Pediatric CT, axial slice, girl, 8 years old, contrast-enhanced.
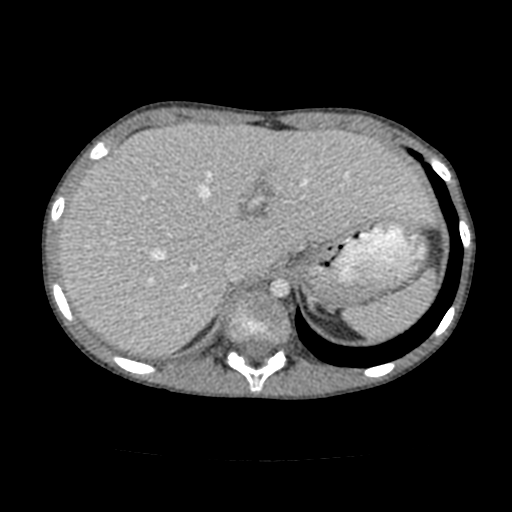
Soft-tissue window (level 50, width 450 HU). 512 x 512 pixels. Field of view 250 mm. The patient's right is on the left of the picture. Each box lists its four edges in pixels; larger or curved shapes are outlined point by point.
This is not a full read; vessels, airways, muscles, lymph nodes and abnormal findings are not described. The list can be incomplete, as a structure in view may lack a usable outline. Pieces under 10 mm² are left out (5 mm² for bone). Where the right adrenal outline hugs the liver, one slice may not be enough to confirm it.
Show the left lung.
Outline (426, 166) (443, 181) (457, 215) (457, 230) (463, 253) (459, 281) (451, 304) (437, 326) (418, 345) (399, 357) (366, 367) (335, 365) (322, 360) (300, 338) (296, 327) (298, 314) (313, 332) (331, 344) (346, 348) (371, 348) (389, 342) (409, 330) (436, 301) (448, 269) (450, 231).
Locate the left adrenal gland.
Outline (302, 282) (306, 284) (314, 295) (326, 307) (334, 312) (334, 315) (328, 313) (316, 304) (314, 305) (316, 311) (324, 316) (324, 319) (318, 319) (309, 310) (307, 306) (305, 292) (301, 284).
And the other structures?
Liver: outline (188, 121) (239, 123) (276, 131) (339, 128) (374, 138) (398, 155) (420, 179) (430, 198) (436, 221) (430, 224) (391, 212) (368, 214) (330, 235) (292, 248) (264, 273) (232, 283) (214, 315) (173, 354) (152, 358) (123, 351) (99, 337) (68, 298) (57, 269) (60, 225) (72, 194) (94, 164) (139, 132)
Spinal canal: left=242, top=336, right=272, bottom=361
Stomach: outline (378, 213) (405, 218) (424, 228) (430, 244) (426, 265) (413, 280) (379, 297) (345, 307) (327, 305) (301, 275) (296, 267) (297, 261) (314, 246)
Spleen: outline (430, 268) (436, 272) (435, 294) (432, 302) (413, 323) (396, 335) (375, 341) (354, 330) (343, 319) (341, 313) (344, 310) (352, 306) (368, 304) (397, 292) (415, 282)
Bones: left=51, top=198, right=64, bottom=220; left=53, top=285, right=72, bottom=319; left=90, top=143, right=107, bottom=159; left=114, top=357, right=153, bottom=374; outline (232, 352) (241, 357) (244, 360) (245, 365) (254, 370) (261, 369) (266, 366) (267, 361) (278, 352) (283, 353) (285, 360) (280, 368) (274, 371) (264, 380) (259, 390) (253, 391) (250, 388) (250, 383) (247, 378) (228, 363) (228, 356); left=365, top=363, right=393, bottom=377; left=432, top=160, right=450, bottom=180; left=435, top=308, right=454, bottom=334; left=460, top=221, right=469, bottom=246
Skin surface: outline (164, 101) (194, 101) (252, 110) (354, 108) (393, 120) (439, 153) (453, 172) (472, 232) (471, 260) (462, 304) (455, 323) (442, 342) (419, 363) (394, 379) (367, 389) (315, 399) (208, 397) (177, 393) (120, 377) (86, 356) (61, 327) (46, 294) (42, 273) (45, 211) (69, 165) (96, 135) (136, 108)